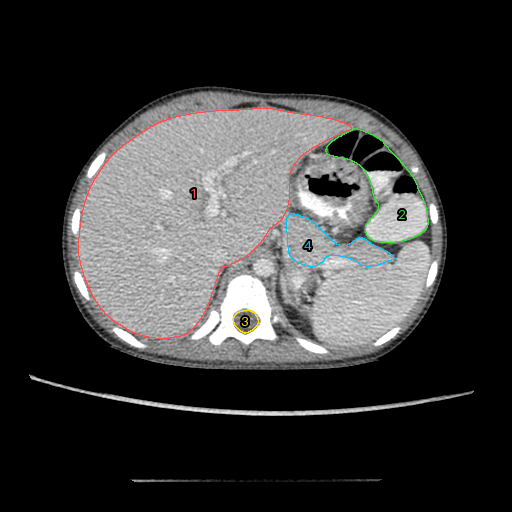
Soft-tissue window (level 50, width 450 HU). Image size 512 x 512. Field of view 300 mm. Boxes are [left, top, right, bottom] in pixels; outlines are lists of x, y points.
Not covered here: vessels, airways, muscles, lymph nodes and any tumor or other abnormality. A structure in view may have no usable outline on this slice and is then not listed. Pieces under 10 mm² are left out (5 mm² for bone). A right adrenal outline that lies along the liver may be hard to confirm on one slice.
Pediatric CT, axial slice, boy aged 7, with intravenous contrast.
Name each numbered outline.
1: liver
2: large intestine
3: spinal canal
4: pancreas
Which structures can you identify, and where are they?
- Liver: outline 252,108 273,108 332,118 349,124 351,129 313,147 297,160 289,174 289,200 282,219 269,229 249,254 221,268 208,305 189,332 155,338 129,331 99,307 80,265 79,228 90,185 117,149 162,120 196,112
- Spinal canal: [233, 310, 258, 333]
- Left adrenal gland: outline 280,269 283,273 286,293 298,307 288,303 283,297 279,282
- Stomach: [285, 266, 316, 302]; outline 317,159 349,162 364,176 368,186 368,207 358,225 350,228 337,227 300,208 296,197 297,177 306,164
- Pancreas: outline 290,213 308,218 337,244 346,245 356,238 362,237 389,252 394,258 377,265 366,266 344,256 329,255 322,262 312,267 301,264 288,253 285,222
- Spleen: outline 416,240 428,247 429,266 421,291 404,317 361,345 338,347 317,340 312,328 311,309 318,286 345,270 392,264 401,249
- Large intestine: outline 353,128 382,140 413,176 428,218 427,227 420,234 395,242 374,241 366,235 365,225 378,208 370,181 355,162 329,155 325,151 332,140
- Bones: [71, 209, 80, 233]; [74, 272, 89, 299]; [87, 153, 105, 177]; [113, 327, 144, 347]; outline 240,275 249,275 256,278 264,287 271,308 269,319 275,337 273,339 256,338 246,344 233,336 228,336 216,345 210,341 209,337 219,327 222,322 220,320 204,336 193,339 192,336 206,322 212,310 221,313 220,307 226,296 228,285 235,277 with a hole 242,308 254,311 261,320 259,325 247,334 239,332 232,321 233,314; [297, 338, 326, 353]; [374, 327, 399, 345]; [426, 262, 437, 286]; [430, 204, 437, 223]
- Skin surface: outline 202,86 322,94 353,100 383,115 418,153 443,208 447,237 445,262 439,285 425,314 387,354 366,363 320,369 186,367 150,361 120,351 103,340 85,320 70,291 62,254 64,211 74,182 99,145 137,110 172,92